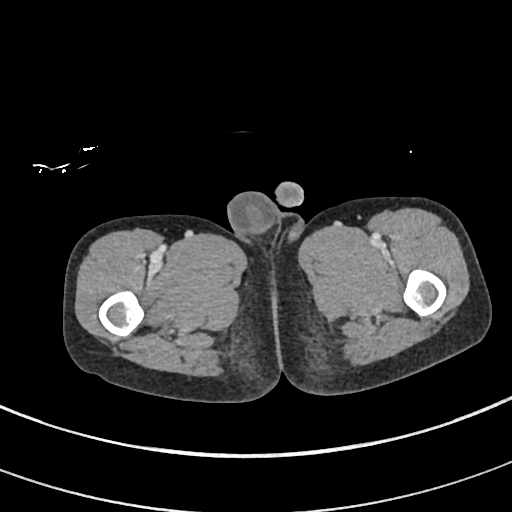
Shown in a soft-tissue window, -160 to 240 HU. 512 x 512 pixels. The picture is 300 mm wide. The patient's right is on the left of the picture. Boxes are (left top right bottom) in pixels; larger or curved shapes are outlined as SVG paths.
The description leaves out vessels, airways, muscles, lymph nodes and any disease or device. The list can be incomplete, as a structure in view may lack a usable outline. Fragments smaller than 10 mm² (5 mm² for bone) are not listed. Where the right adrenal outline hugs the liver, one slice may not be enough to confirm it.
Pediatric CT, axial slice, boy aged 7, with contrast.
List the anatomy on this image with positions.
| Label | Position |
|---|---|
| Gonad | (228 192 274 234) |
| Bone | (99 291 143 336); (403 269 446 315) |
| Body surface (skin) | outline M283 184H293L299 189L301 210L307 215L350 200L379 196L427 198L450 210L471 241L489 293L491 318L482 339L442 363L374 389L343 395H318L283 382L255 399L238 403L178 401L137 393L108 383L74 362L66 347L62 328L64 280L70 254L87 232L117 218L153 214H180L220 221L236 196L244 192H270Z |